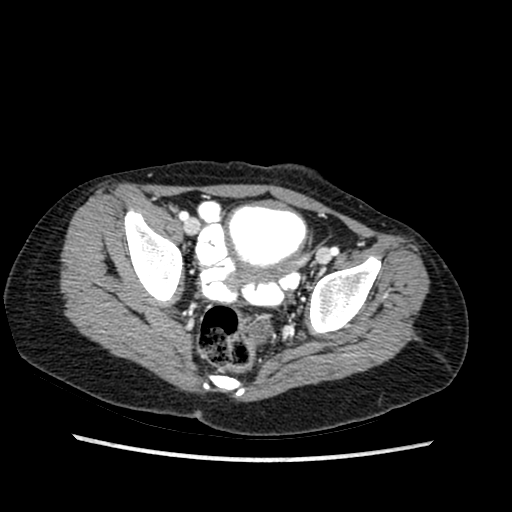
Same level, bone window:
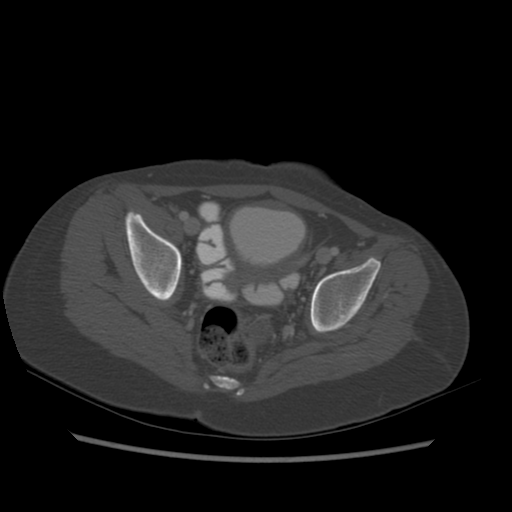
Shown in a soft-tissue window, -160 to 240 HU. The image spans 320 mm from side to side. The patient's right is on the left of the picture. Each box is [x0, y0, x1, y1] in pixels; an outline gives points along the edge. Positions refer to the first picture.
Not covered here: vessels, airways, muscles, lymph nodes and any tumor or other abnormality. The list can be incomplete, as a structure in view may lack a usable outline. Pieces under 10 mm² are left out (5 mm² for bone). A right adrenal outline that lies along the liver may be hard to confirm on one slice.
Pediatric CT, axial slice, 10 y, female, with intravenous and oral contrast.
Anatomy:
| Label | Position |
|---|---|
| Small bowel | outline 207,201 216,201 221,205 223,238 235,272 241,279 259,283 278,278 301,254 310,254 307,262 298,269 298,285 286,293 279,306 257,305 242,296 235,301 219,301 204,295 199,281 200,270 195,246 198,235 205,226 198,214 197,206; area 18.0 cm² |
| Bladder | outline 258,201 275,201 290,207 303,218 307,229 305,243 298,255 289,263 266,271 248,269 239,264 231,255 225,237 225,223 230,211 239,205; area 18.3 cm² |
| Rectum | outline 217,303 233,306 240,313 245,325 257,320 267,320 271,325 269,339 256,346 253,364 246,372 219,369 211,364 198,348 197,332 200,318 208,307; area 14.2 cm² |
| Bone | outline 130,211 141,214 145,223 154,232 174,244 181,254 180,277 175,291 168,300 156,299 144,287 135,272 125,232 125,217; [204, 384, 208, 388]; [210, 376, 239, 389]; [237, 390, 244, 396]; outline 371,256 381,264 361,307 341,327 335,330 317,332 313,328 311,308 312,296 318,283 325,276 358,266 |
| Body surface (skin) | outline 186,160 240,160 304,166 419,233 446,264 465,301 468,343 463,362 453,379 428,397 371,419 314,433 260,437 215,431 190,419 114,407 30,365 14,338 2,288 35,225 63,196 89,180 115,172 |